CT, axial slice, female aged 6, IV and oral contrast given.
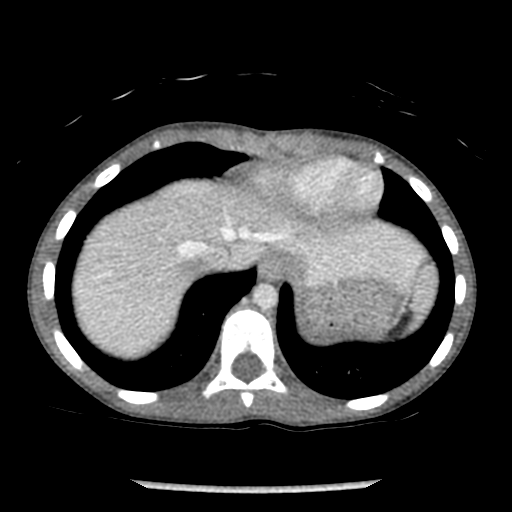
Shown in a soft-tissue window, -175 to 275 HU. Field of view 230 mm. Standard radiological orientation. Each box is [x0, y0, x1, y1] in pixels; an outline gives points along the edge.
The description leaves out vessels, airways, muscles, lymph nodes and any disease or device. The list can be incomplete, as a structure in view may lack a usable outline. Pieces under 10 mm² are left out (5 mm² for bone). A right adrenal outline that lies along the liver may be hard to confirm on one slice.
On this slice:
Vertebral canal: [234, 354, 261, 380]. The right lung is at outline 188,142 236,152 244,158 218,173 170,179 101,215 81,240 69,278 69,302 75,326 85,341 100,354 118,364 132,364 151,356 172,338 182,315 184,300 198,281 248,270 255,272 255,281 226,311 213,347 194,375 161,389 128,389 112,383 92,368 66,336 56,306 56,268 66,235 102,187 141,158. Left lung at outline 384,169 403,180 432,215 451,258 453,305 439,344 428,361 412,375 379,393 335,397 305,383 293,370 280,346 278,306 283,286 288,286 291,291 295,333 312,348 341,344 391,346 407,340 425,325 440,293 440,268 426,244 408,227 380,214 386,188. The heart is at outline 330,157 357,160 373,166 380,172 383,191 375,209 364,215 326,215 311,210 293,197 286,184 292,173 306,163. Esophagus: [258, 256, 287, 284]. The liver is at outline 180,181 220,181 237,186 262,197 284,216 308,222 377,218 413,235 427,249 430,260 423,264 413,291 406,294 393,283 369,276 307,287 295,262 288,255 273,251 248,268 207,271 195,278 185,290 168,334 153,349 132,357 111,355 87,336 76,315 73,278 82,246 102,218. Spleen: outline 428,265 435,266 437,290 431,307 423,321 410,335 405,337 403,336 403,333 409,322 410,305 417,286 420,271. Stomach: outline 362,277 388,282 401,291 400,318 384,338 378,341 347,339 317,345 300,334 295,315 296,296 300,291 317,290 335,282. The bone is at [43, 262, 54, 298]; [55, 331, 81, 368]; [56, 211, 75, 238]; [95, 164, 119, 186]; [119, 391, 155, 404]; outline 244,309 256,312 269,323 273,344 271,370 285,390 277,392 266,388 225,388 206,396 204,394 206,388 222,368 222,333 226,320 238,310 with a hole 248,344 269,371 246,385 230,373 230,364; [241, 392, 253, 406]; [348, 395, 386, 410]; [376, 154, 381, 161]; [409, 177, 431, 200]; [431, 334, 452, 366]; [442, 226, 458, 253]; [455, 275, 466, 303]. The body surface (skin) is at outline 185,122 225,122 268,130 319,128 358,134 395,151 431,183 465,240 475,279 475,303 469,329 459,351 429,386 403,405 360,421 319,427 261,422 202,427 157,423 119,412 94,397 58,366 40,341 28,306 28,275 42,232 63,200 101,163 152,130.